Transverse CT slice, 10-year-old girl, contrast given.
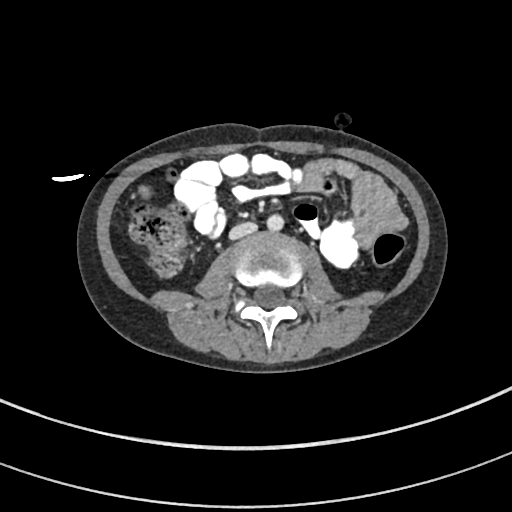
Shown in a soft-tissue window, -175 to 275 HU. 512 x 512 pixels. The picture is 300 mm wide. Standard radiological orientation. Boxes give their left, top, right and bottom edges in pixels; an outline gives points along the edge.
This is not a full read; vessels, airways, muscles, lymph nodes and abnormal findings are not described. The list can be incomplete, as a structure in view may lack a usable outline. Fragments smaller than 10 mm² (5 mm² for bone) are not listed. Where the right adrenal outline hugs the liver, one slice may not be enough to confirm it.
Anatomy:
[{"structure": "small intestine", "location": ["outline (232, 153) (242, 154) (249, 160) (254, 154) (263, 153) (286, 162) (292, 168) (300, 168) (320, 157) (354, 163) (362, 170) (370, 170) (383, 178) (395, 194) (407, 218) (407, 225) (400, 231) (379, 233) (369, 250) (359, 251) (350, 268) (340, 269) (321, 254) (320, 240) (313, 239) (293, 217) (292, 208) (303, 201) (316, 204) (319, 207) (319, 226) (324, 228) (331, 220) (344, 218) (349, 213) (350, 182) (335, 175) (337, 190) (329, 197) (321, 192) (300, 191) (260, 196) (240, 203) (234, 197) (232, 187) (245, 184) (262, 188) (283, 180) (276, 172) (255, 175) (248, 171) (238, 177) (224, 175) (215, 188) (218, 204) (226, 213) (226, 224) (221, 234) (212, 240) (194, 228) (192, 213) (174, 196) (174, 184) (182, 170) (192, 162) (217, 161)"]},
{"structure": "large intestine", "location": ["outline (141, 202) (161, 208) (178, 202) (183, 204) (190, 214) (191, 218) (183, 223) (187, 233) (187, 258) (182, 269) (172, 277) (159, 275) (152, 267) (148, 247) (135, 243) (129, 235) (131, 209)", "left=137, top=185, right=153, bottom=200", "left=165, top=167, right=178, bottom=183", "outline (388, 232) (401, 234) (405, 238) (406, 244) (399, 257) (394, 262) (379, 268) (376, 267) (373, 263) (372, 247) (374, 240) (379, 235)"]},
{"structure": "skeleton", "location": ["outline (290, 256) (294, 256) (292, 260) (299, 265) (301, 272) (299, 279) (292, 285) (284, 286) (268, 281) (257, 285) (245, 285) (236, 276) (236, 271) (242, 264) (242, 269) (247, 271) (251, 275) (256, 274) (260, 270) (271, 270) (278, 272) (282, 277) (286, 278) (291, 273) (291, 261) (289, 257)", "outline (288, 305) (295, 310) (297, 315) (293, 319) (281, 319) (276, 324) (273, 330) (271, 344) (269, 347) (266, 343) (262, 325) (257, 320) (242, 318) (240, 316) (242, 310) (248, 306) (257, 306) (266, 312) (270, 312) (279, 306)"]},
{"structure": "outer skin contour", "location": ["outline (229, 123) (256, 129) (280, 124) (307, 124) (344, 132) (392, 152) (429, 185) (445, 220) (447, 257) (441, 282) (429, 308) (410, 329) (380, 347) (328, 365) (285, 373) (243, 373) (197, 365) (139, 347) (123, 337) (98, 312) (82, 280) (76, 254) (80, 214) (94, 185) (123, 158) (153, 142) (193, 128)"]}]